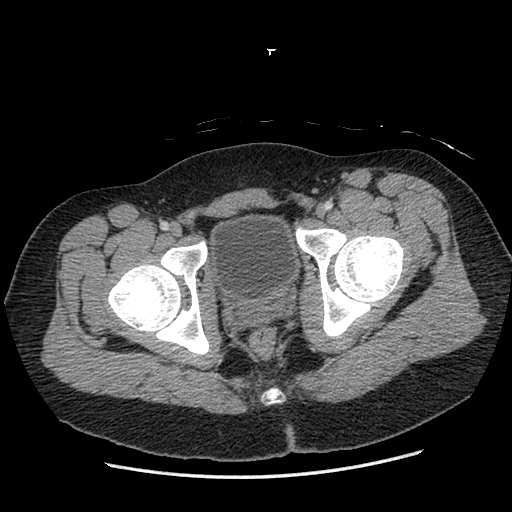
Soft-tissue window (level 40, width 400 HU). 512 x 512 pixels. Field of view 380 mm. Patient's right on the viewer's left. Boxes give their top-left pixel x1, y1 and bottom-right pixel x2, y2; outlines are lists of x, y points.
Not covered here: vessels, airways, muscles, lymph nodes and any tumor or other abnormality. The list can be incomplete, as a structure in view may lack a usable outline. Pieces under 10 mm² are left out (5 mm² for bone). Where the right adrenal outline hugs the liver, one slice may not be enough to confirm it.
Transverse CT slice, male, 16 years old, IV contrast given.
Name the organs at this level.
Urinary bladder, rectum, right femoral head and left femoral head.
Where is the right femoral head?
Outline [142, 265, 154, 265, 165, 270, 173, 278, 179, 292, 178, 306, 172, 318, 158, 329, 150, 331, 138, 329, 124, 321, 113, 310, 109, 300, 110, 292, 120, 278, 129, 270]; 19.5 cm².
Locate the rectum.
Outline [261, 326, 272, 326, 276, 333, 275, 348, 268, 354, 257, 353, 253, 350, 249, 342, 249, 336, 252, 331]; 3.7 cm².
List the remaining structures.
- Urinary bladder: outline [249, 216, 280, 219, 289, 233, 296, 258, 296, 270, 289, 282, 275, 293, 258, 300, 240, 299, 226, 293, 216, 279, 213, 258, 214, 231, 228, 221]; 32.6 cm²
- Left femoral head: outline [362, 236, 389, 238, 397, 242, 402, 250, 401, 269, 394, 288, 386, 296, 371, 302, 362, 301, 349, 294, 339, 284, 335, 274, 336, 260, 343, 247]; 19.7 cm²
- Other bones: outline [199, 243, 204, 244, 207, 251, 205, 260, 195, 273, 195, 291, 201, 326, 208, 344, 207, 350, 203, 353, 195, 353, 172, 341, 159, 339, 154, 332, 173, 318, 180, 302, 180, 292, 174, 278, 160, 265, 162, 258, 173, 248]; outline [268, 390, 281, 391, 285, 396, 284, 401, 281, 403, 265, 403, 262, 400, 262, 396]; outline [323, 228, 341, 233, 348, 241, 340, 250, 334, 264, 334, 274, 338, 284, 349, 295, 369, 305, 366, 312, 356, 318, 338, 335, 329, 335, 324, 330, 324, 303, 318, 262, 311, 254, 302, 249, 296, 238, 296, 233, 300, 229, 318, 230]
- Skin surface: outline [256, 142, 289, 144, 331, 156, 396, 148, 417, 150, 439, 161, 471, 188, 511, 253, 509, 297, 495, 344, 475, 386, 461, 403, 438, 417, 368, 447, 334, 453, 286, 455, 235, 465, 159, 457, 75, 430, 59, 418, 36, 386, 18, 349, 6, 310, 6, 293, 29, 237, 50, 211, 76, 194, 136, 184, 190, 156]